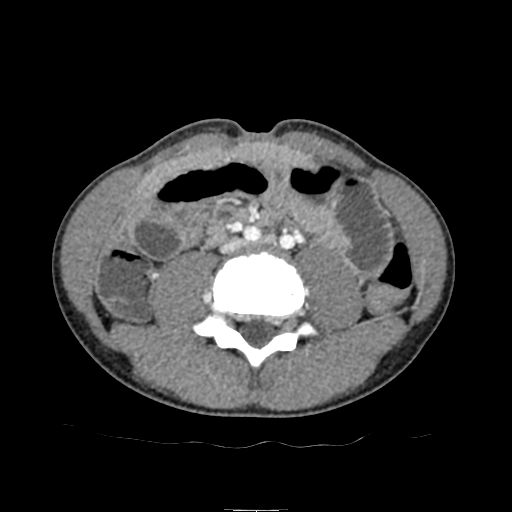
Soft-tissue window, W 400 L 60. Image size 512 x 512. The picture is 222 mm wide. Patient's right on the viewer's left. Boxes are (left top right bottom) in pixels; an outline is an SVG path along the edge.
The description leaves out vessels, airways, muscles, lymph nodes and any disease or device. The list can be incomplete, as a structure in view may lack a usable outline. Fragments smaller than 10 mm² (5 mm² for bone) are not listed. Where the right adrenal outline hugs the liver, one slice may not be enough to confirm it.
Pediatric CT, axial slice, 5-year-old male, contrast-enhanced.
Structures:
- Small intestine: outline M251 141L290 148L367 179L387 217L391 233L389 257L374 277L369 279L359 275L336 247L312 241L304 229L291 221L259 226L257 222L261 217L262 203L241 195H223L213 203L212 214L215 217L221 204L244 208L248 213L246 222L236 219L224 224L230 234L228 238L213 245L190 248L163 262L151 261L116 231L139 185L156 166L184 156Z
- Large intestine: outline M111 234L126 241L150 265L152 314L145 321L131 322L115 316L105 307L96 293L94 281L98 259L106 238Z; (365 240 414 315)
- Bones: outline M214 315L220 316L227 326L238 332L250 346L257 349H261L277 335L286 332L295 333L305 324H308L313 332L307 334L300 333L297 336L296 345L292 350H276L266 356L257 366H254L241 350L235 347L222 348L217 344L212 335H200L195 331L194 326L201 323L209 316Z; outline M261 252L280 258L294 267L307 290L299 309L286 316L216 311L212 306V288L217 273L232 258Z
- Skin surface: outline M207 119L228 120L256 130L289 120H309L333 128L409 178L441 214L454 255L453 286L447 307L418 354L382 387L340 407L304 416L205 415L166 405L134 391L103 369L75 337L60 309L52 277L54 243L69 207L94 179L111 167L174 130Z